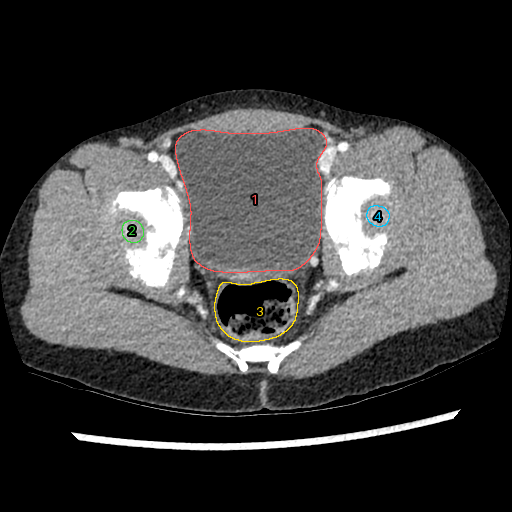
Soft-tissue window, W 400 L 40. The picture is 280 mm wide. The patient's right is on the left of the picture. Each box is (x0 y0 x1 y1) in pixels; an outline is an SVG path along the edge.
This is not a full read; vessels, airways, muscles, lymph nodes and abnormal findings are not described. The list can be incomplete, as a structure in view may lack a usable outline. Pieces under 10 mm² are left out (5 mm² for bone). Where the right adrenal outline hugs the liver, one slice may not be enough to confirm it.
CT, axial slice, female, 9 years old, IV contrast given.
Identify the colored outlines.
1: urinary bladder
2: right femoral head
3: rectum
4: left femoral head
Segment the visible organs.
[{"structure": "urinary bladder", "location": ["outline M295 128L316 129L326 139V146L316 163L321 179V229L313 254L293 270L222 272L201 266L190 250L191 212L175 154L178 138L188 131L200 129L268 133Z"]},
{"structure": "rectum", "location": ["outline M278 278L291 280L297 287V312L292 325L276 337L259 341H241L228 336L220 328L215 317L214 302L219 285L222 282L250 284Z"]},
{"structure": "right femoral head", "location": ["(121 220 143 242)"]},
{"structure": "left femoral head", "location": ["(366 205 389 226)"]},
{"structure": "other bones", "location": ["outline M162 186L172 190L178 199L182 227L173 250L167 280L162 285L154 286L148 285L131 273L132 266L126 256L129 250L146 246V236L153 227L139 212L121 208L114 201L121 192H141Z", "outline M294 342L298 344L297 347L282 359L279 363L277 370L274 372L270 371L268 368V363L266 361H249L247 363V368L245 370H242L232 357H230L218 348V344H224L235 351H239L251 346H271L275 348H282Z", "outline M344 177L380 179L389 186L387 193L374 194L360 206L359 218L363 233L369 238L378 234L386 237L380 260L374 267H366L352 274L344 270L338 252L340 245L328 233L325 221L327 187L333 180Z"]},
{"structure": "skin surface", "location": ["outline M245 89L288 92L346 110L408 122L450 144L476 168L510 224V292L499 329L487 345L419 377L362 395L314 408L237 416L184 411L134 401L44 373L25 361L1 298L0 252L1 242L37 180L66 152L88 138L140 122L201 96Z"]}]